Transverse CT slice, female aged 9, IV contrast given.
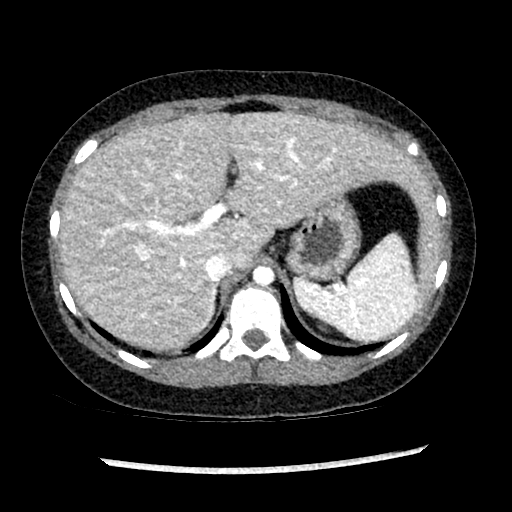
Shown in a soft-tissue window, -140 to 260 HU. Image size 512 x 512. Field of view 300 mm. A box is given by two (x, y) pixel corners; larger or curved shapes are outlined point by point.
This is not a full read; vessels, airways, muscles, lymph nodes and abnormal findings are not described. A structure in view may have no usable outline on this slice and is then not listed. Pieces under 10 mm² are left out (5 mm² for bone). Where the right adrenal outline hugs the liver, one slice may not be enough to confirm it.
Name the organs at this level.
Vertebral canal, right lung, left lung, liver, spleen, stomach, right adrenal and left kidney.
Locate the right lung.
At (193, 330)-(213, 349).
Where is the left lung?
Outline (283, 292) (287, 296) (293, 315) (297, 319) (301, 327) (308, 334) (320, 342) (328, 344) (330, 346) (334, 346) (336, 348) (363, 349) (360, 349) (355, 352) (326, 353) (323, 351) (317, 351) (303, 343) (290, 328) (284, 316) (284, 307) (282, 304).
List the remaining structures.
Vertebral canal: (242, 328)-(265, 348)
Liver: outline (212, 112) (302, 114) (358, 130) (403, 154) (429, 182) (438, 215) (437, 270) (423, 305) (414, 312) (418, 293) (418, 212) (401, 186) (393, 181) (378, 180) (349, 189) (293, 225) (276, 229) (246, 267) (234, 268) (225, 253) (211, 257) (205, 264) (205, 272) (211, 281) (206, 315) (195, 334) (179, 346) (167, 349) (141, 347) (116, 336) (92, 319) (70, 289) (60, 255) (61, 220) (72, 182) (84, 165) (114, 140)
Spleen: outline (390, 232) (395, 232) (403, 241) (415, 282) (413, 312) (401, 328) (379, 339) (361, 341) (345, 335) (300, 307) (294, 293) (294, 277) (330, 291) (344, 290) (352, 268)
Stomach: outline (339, 198) (349, 202) (360, 227) (360, 246) (353, 263) (341, 274) (327, 280) (298, 275) (285, 261) (293, 233) (317, 210)
Right adrenal: outline (214, 288) (216, 290) (216, 293) (212, 316) (206, 326) (198, 333) (199, 329) (207, 318) (212, 292)
Left kidney: (316, 322)-(329, 332)
Bone: (50, 211)-(60, 236); (59, 284)-(76, 313); (75, 140)-(96, 163); (118, 351)-(150, 368); outline (223, 327) (225, 327) (228, 330) (229, 337) (214, 352) (208, 356) (203, 358) (196, 357) (196, 354) (205, 347); outline (249, 287) (269, 292) (277, 302) (281, 319) (279, 334) (289, 355) (286, 361) (269, 354) (257, 358) (240, 354) (229, 361) (220, 357) (221, 350) (232, 337) (229, 312) (234, 296) with a hole (253, 327) (261, 329) (270, 339) (255, 352) (241, 339) (242, 334); (296, 342)-(320, 360); outline (403, 333) (407, 333) (407, 335) (398, 346) (383, 355) (374, 357) (388, 343); (408, 143)-(417, 155); (435, 261)-(446, 287); (436, 195)-(446, 216)
Body surface (skin): outline (205, 69) (296, 70) (358, 80) (385, 92) (414, 112) (436, 135) (456, 164) (469, 194) (475, 224) (475, 259) (469, 289) (453, 326) (435, 354) (408, 382) (386, 397) (365, 405) (298, 419) (270, 417) (246, 421) (139, 411) (113, 403) (82, 383) (63, 364) (45, 338) (26, 293) (20, 254) (26, 203) (44, 160) (84, 113) (114, 92) (154, 76)